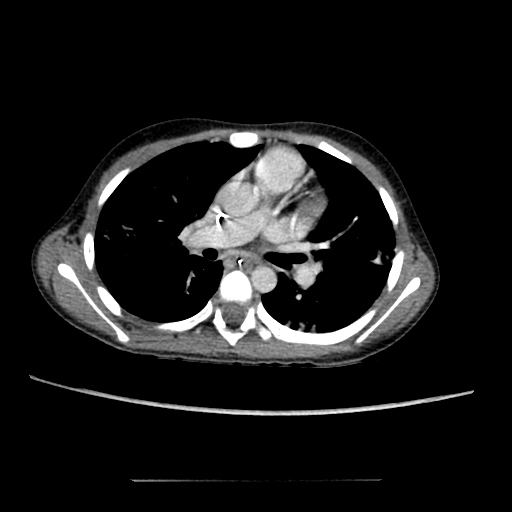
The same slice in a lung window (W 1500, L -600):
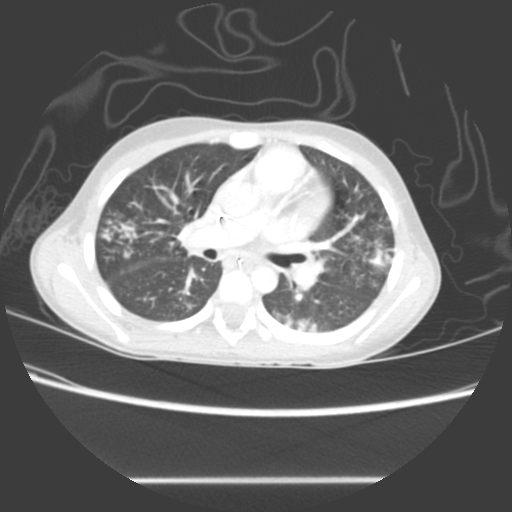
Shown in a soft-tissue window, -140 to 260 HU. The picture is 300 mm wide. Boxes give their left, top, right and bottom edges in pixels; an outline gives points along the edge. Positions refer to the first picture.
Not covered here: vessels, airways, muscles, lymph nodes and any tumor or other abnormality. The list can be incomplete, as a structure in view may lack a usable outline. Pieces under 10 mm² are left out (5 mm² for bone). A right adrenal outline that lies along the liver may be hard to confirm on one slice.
Axial CT image, boy aged 7, with intravenous contrast.
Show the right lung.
Outline (195, 142) (224, 142) (238, 149) (257, 147) (258, 150) (245, 166) (219, 186) (205, 212) (187, 223) (176, 236) (189, 256) (202, 257) (209, 248) (217, 253) (214, 260) (221, 263) (222, 270) (215, 291) (196, 313) (184, 319) (145, 319) (124, 308) (100, 276) (94, 248) (98, 220) (106, 202) (128, 175) (169, 150) with a hole (190, 270) (195, 276) (187, 288) (185, 281).
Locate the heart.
Outline (276, 145) (293, 147) (321, 186) (326, 204) (314, 226) (294, 244) (283, 249) (266, 249) (249, 243) (234, 247) (211, 245) (202, 234) (201, 223) (219, 190) (259, 155).
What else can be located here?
Spinal canal: outline (232, 303) (239, 304) (244, 310) (243, 320) (237, 326) (229, 326) (225, 322) (223, 317) (224, 307)
Left lung: outline (301, 145) (333, 156) (365, 177) (381, 199) (395, 240) (391, 256) (386, 255) (384, 260) (378, 253) (371, 260) (376, 265) (389, 265) (379, 294) (357, 318) (331, 331) (319, 331) (306, 321) (300, 321) (296, 327) (289, 320) (282, 323) (266, 310) (262, 302) (263, 295) (277, 285) (280, 273) (295, 283) (294, 297) (300, 300) (302, 292) (316, 281) (324, 269) (323, 260) (317, 259) (313, 252) (331, 246) (329, 239) (311, 241) (308, 238) (328, 208) (329, 195) (315, 169) (301, 153); left=277, top=254, right=305, bottom=268
Esophagus: outline (235, 254) (243, 254) (250, 257) (253, 260) (252, 267) (245, 271) (234, 267) (230, 261) (230, 258) (232, 255)
Bones: outline (61, 263) (68, 265) (73, 270) (83, 290) (98, 309) (126, 335) (128, 338) (126, 341) (122, 341) (118, 338) (118, 335) (114, 328) (96, 311) (81, 290) (71, 280) (64, 277) (58, 271) (58, 266); outline (87, 234) (91, 235) (93, 241) (93, 262) (91, 268) (89, 268) (86, 264) (83, 251) (84, 240); outline (99, 287) (102, 287) (117, 303) (119, 307) (118, 315) (112, 312) (102, 301) (98, 293); outline (126, 169) (128, 171) (123, 178) (109, 195) (101, 203) (99, 203) (99, 198) (104, 188) (117, 174); outline (209, 302) (211, 302) (212, 306) (211, 312) (207, 317) (193, 326) (183, 330) (172, 330) (159, 327) (163, 324) (180, 322) (191, 318) (199, 313); outline (250, 308) (253, 308) (254, 310) (255, 325) (254, 327) (249, 328) (232, 345) (220, 333) (213, 322) (215, 312) (217, 309) (220, 311) (221, 318) (225, 324) (224, 329) (226, 331) (231, 333) (241, 333) (243, 330) (240, 327); outline (234, 271) (240, 271) (249, 281) (251, 293) (250, 297) (245, 301) (228, 300) (223, 298) (221, 295) (220, 287) (223, 278); outline (242, 132) (254, 133) (257, 136) (257, 140) (253, 144) (247, 146) (234, 145) (230, 140) (231, 135) (234, 133); outline (260, 303) (264, 310) (274, 320) (283, 326) (295, 331) (312, 334) (335, 332) (349, 326) (372, 310) (374, 313) (364, 326) (341, 341) (332, 344) (309, 344) (285, 341) (279, 339) (272, 333) (268, 338) (264, 339) (260, 334) (260, 329) (263, 328) (268, 331) (269, 328) (261, 320) (256, 311) (258, 304); outline (321, 142) (325, 142) (347, 156) (350, 159) (350, 162) (321, 149) (318, 146); outline (415, 277) (419, 278) (420, 281) (418, 287) (403, 298) (380, 323) (361, 341) (358, 342) (358, 338) (379, 320) (393, 305) (410, 281); outline (380, 188) (383, 188) (387, 192) (393, 202) (397, 212) (396, 223) (392, 220) (386, 209) (380, 194); outline (401, 251) (403, 253) (403, 260) (400, 274) (397, 281) (390, 290) (388, 289) (389, 273) (394, 258)
Skin surface: outline (179, 118) (247, 124) (319, 122) (349, 130) (371, 143) (399, 176) (437, 261) (437, 290) (426, 311) (383, 351) (363, 361) (335, 367) (229, 365) (137, 355) (106, 345) (71, 326) (48, 304) (36, 285) (31, 259) (37, 242) (61, 217) (98, 163) (116, 144) (146, 126)